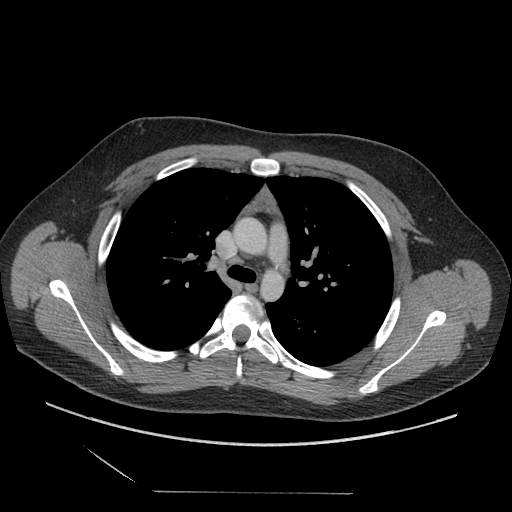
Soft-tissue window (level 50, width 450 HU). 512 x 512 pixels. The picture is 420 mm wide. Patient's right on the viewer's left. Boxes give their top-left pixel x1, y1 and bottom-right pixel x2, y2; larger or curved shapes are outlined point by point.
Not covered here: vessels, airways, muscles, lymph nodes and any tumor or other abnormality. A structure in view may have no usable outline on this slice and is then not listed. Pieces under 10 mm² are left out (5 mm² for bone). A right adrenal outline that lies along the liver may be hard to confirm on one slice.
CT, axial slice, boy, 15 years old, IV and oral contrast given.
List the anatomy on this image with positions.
The vertebral canal is at outline [239, 325, 245, 325, 248, 327, 250, 331, 249, 338, 241, 343, 237, 343, 232, 339, 232, 332, 234, 328]. Right lung at outline [190, 168, 245, 174, 260, 178, 263, 183, 235, 218, 216, 235, 213, 239, 215, 245, 203, 262, 203, 270, 214, 272, 230, 290, 229, 298, 211, 326, 198, 339, 177, 349, 157, 349, 139, 341, 122, 322, 108, 290, 106, 265, 116, 235, 133, 204, 153, 184] with a hole [189, 251, 197, 253, 198, 259, 182, 263, 161, 257, 183, 257] with a hole [168, 278, 170, 282, 162, 286, 161, 283]. The left lung is at outline [276, 176, 324, 178, 344, 186, 375, 219, 389, 249, 393, 280, 387, 312, 373, 336, 358, 351, 336, 363, 311, 365, 301, 361, 276, 338, 272, 330, 266, 306, 282, 296, 289, 280, 294, 277, 288, 224, 267, 183, 269, 178] with a hole [304, 220, 310, 233, 308, 236, 303, 232] with a hole [316, 244, 320, 246, 314, 261, 316, 266, 301, 268, 299, 261, 308, 259] with a hole [320, 272, 324, 277, 318, 281, 316, 276] with a hole [296, 275, 311, 283, 300, 288, 295, 283] with a hole [330, 281, 339, 285, 332, 288, 328, 285]. The thymus is at outline [263, 185, 267, 187, 281, 216, 266, 208, 259, 208, 249, 211, 239, 217, 238, 216, 240, 212]. Esophagus: x1=244 y1=283 x2=258 y2=292. Bone: outline [54, 280, 60, 280, 65, 284, 79, 316, 88, 329, 91, 336, 118, 365, 122, 371, 120, 374, 114, 373, 111, 370, 108, 359, 94, 344, 81, 324, 72, 306, 63, 298, 55, 296, 51, 292, 49, 284]; outline [117, 211, 120, 212, 119, 223, 107, 255, 101, 262, 99, 260, 100, 242, 108, 224, 112, 219, 113, 215]; outline [112, 325, 114, 325, 142, 346, 157, 352, 172, 352, 174, 356, 164, 361, 144, 360, 134, 355, 121, 343, 116, 337]; outline [190, 159, 194, 161, 187, 167, 158, 178, 158, 174, 166, 168, 168, 164, 172, 161]; x1=190 y1=343 x2=198 y2=353; outline [236, 296, 247, 297, 251, 303, 247, 302, 243, 306, 251, 318, 260, 325, 268, 322, 273, 336, 291, 356, 304, 364, 330, 372, 332, 375, 329, 377, 307, 376, 287, 367, 279, 358, 274, 363, 255, 347, 246, 345, 251, 331, 244, 323, 238, 324, 232, 330, 231, 337, 235, 345, 232, 350, 221, 348, 205, 357, 201, 357, 200, 351, 202, 348, 224, 332, 222, 326, 217, 331, 208, 333, 215, 321, 223, 318, 227, 304]; x1=236 y1=358 x2=241 y2=375; outline [262, 158, 271, 159, 277, 163, 278, 169, 276, 173, 269, 173, 263, 175, 258, 174, 252, 170, 252, 162, 256, 159]; outline [349, 181, 359, 188, 379, 209, 387, 222, 389, 227, 389, 234, 384, 230, 367, 205, 349, 187]; outline [436, 310, 441, 311, 446, 315, 443, 323, 440, 325, 433, 325, 428, 327, 407, 354, 397, 363, 387, 369, 378, 378, 376, 382, 377, 388, 375, 390, 365, 392, 360, 391, 360, 388, 364, 386, 381, 370, 398, 360, 414, 344, 420, 335, 428, 316]; outline [397, 299, 399, 300, 399, 311, 396, 321, 385, 341, 377, 348, 375, 346, 377, 334, 392, 304]. The body surface (skin) is at outline [152, 116, 208, 118, 266, 132, 356, 136, 397, 148, 422, 163, 493, 243, 510, 273, 510, 290, 503, 318, 484, 367, 456, 389, 409, 411, 359, 423, 327, 423, 288, 416, 235, 413, 177, 415, 133, 409, 86, 393, 25, 355, 14, 338, 2, 295, 1, 236, 36, 195, 107, 135, 127, 122].